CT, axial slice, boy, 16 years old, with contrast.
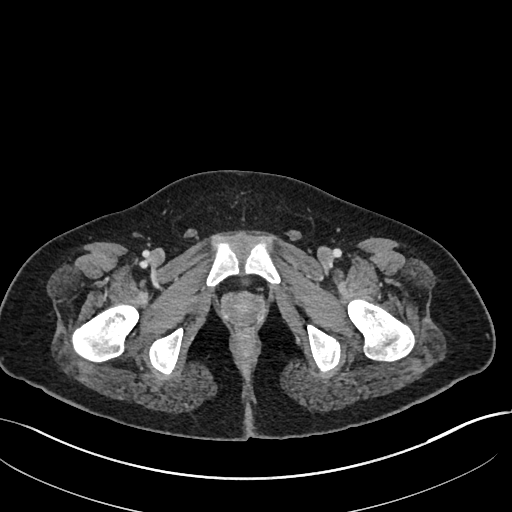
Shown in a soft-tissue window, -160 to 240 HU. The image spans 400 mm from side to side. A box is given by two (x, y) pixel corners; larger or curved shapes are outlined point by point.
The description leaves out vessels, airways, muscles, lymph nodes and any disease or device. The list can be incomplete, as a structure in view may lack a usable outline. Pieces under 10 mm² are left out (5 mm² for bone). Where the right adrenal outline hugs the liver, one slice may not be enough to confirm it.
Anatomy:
[{"structure": "upper right femur", "location": ["outline (118, 306) (131, 306) (138, 314) (136, 322) (124, 336) (122, 351) (103, 361) (87, 359) (80, 355) (72, 344) (73, 332) (103, 312)"]},
{"structure": "prostate gland", "location": ["outline (238, 295) (250, 295) (254, 297) (259, 303) (259, 310) (256, 317) (248, 323) (237, 323) (228, 314) (228, 305) (230, 301)"]},
{"structure": "bladder", "location": ["(239, 277)-(249, 285)"]},
{"structure": "upper left femur", "location": ["outline (355, 300) (363, 301) (379, 308) (410, 330) (413, 336) (413, 344) (404, 356) (392, 360) (375, 360) (365, 354) (363, 347) (366, 340) (365, 337) (348, 314) (348, 305)"]},
{"structure": "remaining bones", "location": ["outline (179, 328) (183, 330) (179, 352) (173, 368) (168, 374) (166, 374) (152, 365) (149, 356) (149, 351) (156, 340) (168, 336)", "outline (222, 243) (227, 244) (230, 250) (235, 255) (235, 258) (237, 260) (238, 272) (227, 275) (215, 285) (208, 285) (206, 281) (216, 259) (218, 245)", "outline (259, 244) (264, 245) (264, 248) (271, 263) (279, 276) (280, 280) (278, 283) (272, 283) (258, 273) (246, 272) (246, 263) (251, 251)", "outline (309, 325) (332, 337) (339, 344) (339, 359) (336, 365) (332, 368) (322, 371) (316, 363) (312, 355) (309, 342) (307, 329)"]},
{"structure": "body surface (skin)", "location": ["outline (213, 170) (246, 170) (293, 178) (396, 220) (440, 244) (467, 275) (489, 313) (495, 334) (491, 360) (483, 369) (442, 393) (374, 423) (325, 435) (242, 441) (184, 439) (127, 427) (85, 413) (1, 370) (1, 297) (22, 265) (39, 248) (73, 228) (129, 208) (177, 180)"]}]